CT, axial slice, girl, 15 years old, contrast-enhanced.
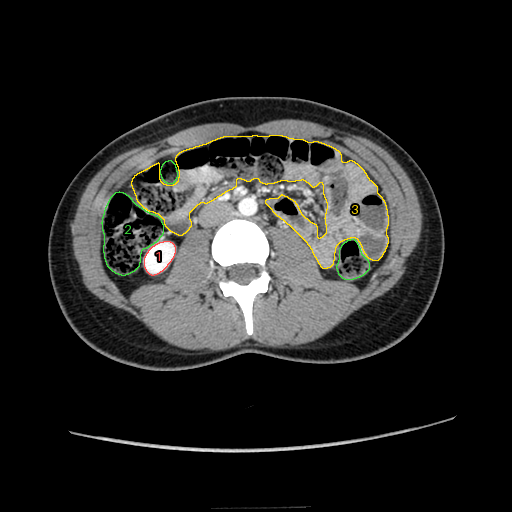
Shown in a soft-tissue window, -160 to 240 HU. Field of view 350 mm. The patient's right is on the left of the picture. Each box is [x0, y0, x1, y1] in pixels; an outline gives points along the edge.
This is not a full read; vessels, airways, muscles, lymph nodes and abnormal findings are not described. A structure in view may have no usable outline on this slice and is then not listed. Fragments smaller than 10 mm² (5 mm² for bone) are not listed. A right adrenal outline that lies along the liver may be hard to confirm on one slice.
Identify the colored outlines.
1: right kidney
2: large intestine
3: small intestine
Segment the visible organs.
- Large intestine: outline 119,191 128,195 146,211 158,216 163,224 163,233 159,239 141,251 139,266 125,275 115,273 107,266 103,252 102,217 110,197; outline 168,160 171,160 175,164 177,171 177,177 173,183 165,182 160,174 162,164; outline 350,239 354,239 357,242 361,253 369,262 369,269 359,277 353,279 344,279 338,274 336,265 339,259 339,249 341,245
- Small intestine: outline 252,135 282,135 308,142 318,141 338,150 343,162 352,160 357,163 377,186 377,192 386,205 388,243 382,256 378,260 368,258 358,240 351,237 336,246 333,264 322,268 307,243 265,203 266,199 277,198 281,194 292,199 301,213 316,224 319,238 326,232 324,218 327,208 321,182 312,187 302,179 265,184 257,178 250,181 238,178 235,187 207,203 201,202 189,213 191,226 182,235 170,231 157,213 147,210 137,201 131,185 137,173 158,162 160,180 172,185 179,176 175,161 179,152 223,136
- Right kidney: outline 163,241 170,241 174,244 174,256 162,271 157,274 151,275 146,271 144,267 144,257 152,246
- Skeleton: outline 235,221 251,221 264,233 269,246 269,253 263,265 243,262 222,266 213,258 212,246 214,237 223,225; outline 264,271 270,278 268,282 268,288 265,292 260,292 254,298 252,304 253,331 251,334 248,334 245,327 244,315 240,305 232,296 225,296 219,285 220,282 227,283 230,281 233,281 240,285 247,285 252,280 257,279
- Outer skin contour: outline 234,96 300,98 352,114 397,143 426,177 443,226 441,274 425,314 396,344 374,355 340,363 307,363 244,353 200,367 157,371 121,363 101,354 84,342 68,323 52,286 48,242 54,215 74,177 96,153 129,130 183,106